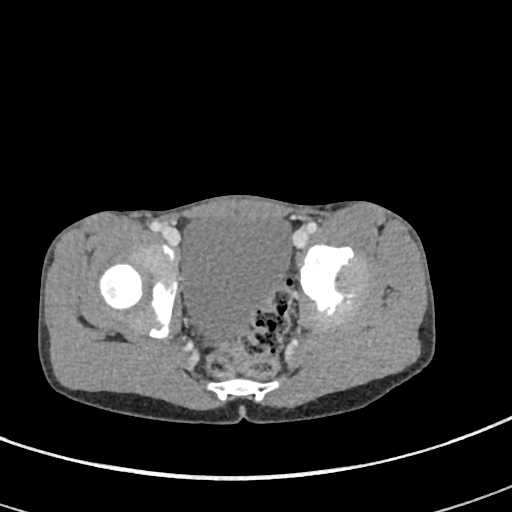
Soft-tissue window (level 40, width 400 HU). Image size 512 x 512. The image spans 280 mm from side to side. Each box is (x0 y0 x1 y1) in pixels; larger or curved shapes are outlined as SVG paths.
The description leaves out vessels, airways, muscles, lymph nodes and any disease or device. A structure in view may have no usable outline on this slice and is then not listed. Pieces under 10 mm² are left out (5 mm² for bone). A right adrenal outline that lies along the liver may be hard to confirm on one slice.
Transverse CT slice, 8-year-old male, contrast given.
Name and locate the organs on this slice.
Right femoral head: (99 264 142 309). Urinary bladder: outline M218 215L284 218L291 228V243L285 274L268 300L235 334L213 340L197 330L184 303L182 240L189 222Z. Rectum: (204 350 238 381). Large intestine: outline M289 273L293 275L295 282L293 316L285 337L279 370L268 380L254 379L240 374L230 359L218 348L235 337L272 299Z. The other bones are at outline M158 283L162 284L165 288H170L172 286L175 287L171 307V314L167 324V333L163 337H154L150 333L154 329L159 330L163 325L159 320L152 304L154 287Z; (209 380 276 399); (301 246 352 313). Outer skin contour: outline M232 194L263 196L300 205L360 200L400 216L419 237L433 292L435 346L426 366L370 405L340 415L293 423H166L111 413L61 395L46 379L38 354L40 280L46 253L54 239L71 224L98 212L159 211Z.